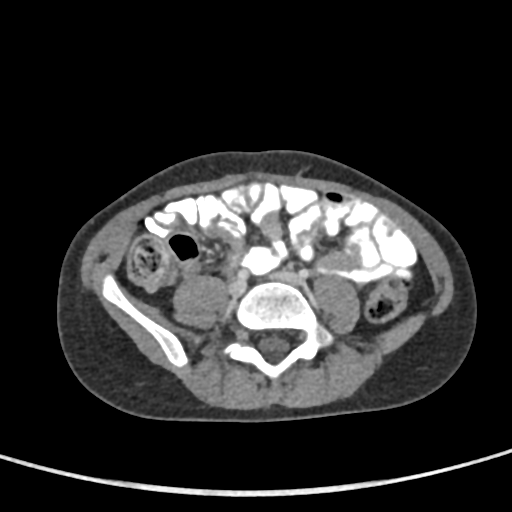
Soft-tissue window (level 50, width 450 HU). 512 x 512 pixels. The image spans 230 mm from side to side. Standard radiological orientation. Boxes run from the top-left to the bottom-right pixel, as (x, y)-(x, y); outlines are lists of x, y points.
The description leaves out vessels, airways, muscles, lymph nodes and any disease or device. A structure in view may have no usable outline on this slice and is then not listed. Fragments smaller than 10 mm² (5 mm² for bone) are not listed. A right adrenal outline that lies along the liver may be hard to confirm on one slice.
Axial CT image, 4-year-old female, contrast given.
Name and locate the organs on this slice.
- Small intestine: outline (252, 179) (345, 192) (373, 204) (403, 229) (417, 250) (413, 278) (388, 274) (374, 284) (362, 287) (338, 275) (314, 271) (297, 258) (260, 275) (251, 275) (244, 267) (227, 271) (228, 244) (218, 237) (201, 243) (202, 270) (182, 275) (164, 237) (145, 227) (146, 215) (169, 202) (224, 190)
- Large intestine: (126, 234)-(177, 287); (362, 276)-(412, 324)
- Bones: outline (107, 276) (111, 276) (123, 296) (140, 313) (166, 329) (178, 340) (187, 359) (183, 365) (178, 366) (172, 363) (160, 343) (145, 327) (104, 296) (103, 284) (104, 279); outline (271, 282) (287, 284) (297, 290) (313, 312) (317, 324) (332, 337) (330, 343) (317, 348) (313, 357) (299, 357) (275, 377) (251, 362) (234, 359) (225, 351) (228, 346) (235, 343) (248, 346) (256, 350) (268, 364) (276, 366) (307, 339) (307, 332) (301, 328) (253, 329) (239, 320) (238, 309) (246, 295) (256, 286)
- Skin surface: outline (258, 150) (309, 152) (354, 168) (420, 207) (455, 239) (473, 280) (475, 328) (461, 364) (439, 388) (410, 405) (389, 410) (272, 422) (160, 421) (141, 419) (109, 405) (77, 378) (64, 355) (58, 334) (57, 296) (62, 263) (78, 231) (111, 202) (169, 166) (215, 152)